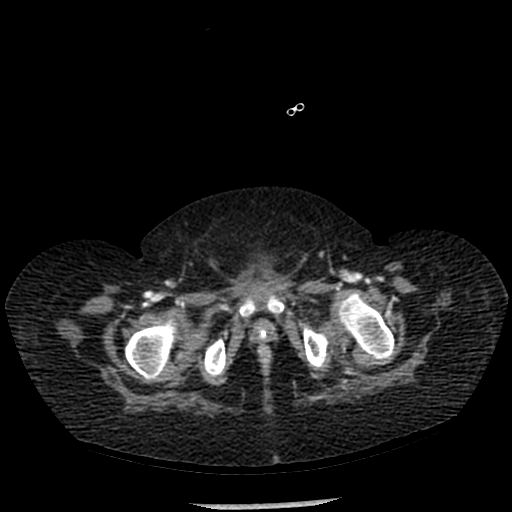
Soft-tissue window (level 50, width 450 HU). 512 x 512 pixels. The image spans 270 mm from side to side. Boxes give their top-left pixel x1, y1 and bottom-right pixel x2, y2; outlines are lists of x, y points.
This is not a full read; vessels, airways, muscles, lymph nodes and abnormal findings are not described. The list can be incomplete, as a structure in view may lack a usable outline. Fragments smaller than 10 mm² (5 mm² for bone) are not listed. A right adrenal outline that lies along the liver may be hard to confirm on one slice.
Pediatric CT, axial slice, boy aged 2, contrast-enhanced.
Structures:
[{"structure": "upper right femur", "location": ["x1=125 y1=326 x2=173 y2=380"], "area": "area 5.4 cm²"},
{"structure": "upper left femur", "location": ["outline [353, 293, 357, 293, 370, 308, 379, 313, 392, 333, 394, 346, 389, 357, 375, 359, 372, 354, 366, 352, 339, 318, 338, 309, 340, 304, 347, 296]"], "area": "area 6.1 cm²"},
{"structure": "remaining bones", "location": ["x1=166 y1=318 x2=177 y2=330", "x1=204 y1=340 x2=225 y2=374", "x1=240 y1=301 x2=254 y2=316", "x1=268 y1=298 x2=283 y2=314", "x1=303 y1=329 x2=327 y2=366"]},
{"structure": "body surface (skin)", "location": ["outline [271, 184, 301, 188, 329, 200, 378, 238, 410, 229, 442, 230, 467, 240, 486, 256, 505, 286, 507, 304, 489, 359, 462, 406, 434, 427, 364, 451, 320, 461, 269, 467, 208, 467, 161, 461, 109, 450, 77, 437, 40, 393, 12, 332, 6, 300, 22, 269, 44, 250, 72, 240, 96, 239, 133, 248, 162, 220, 195, 200, 229, 189]"]}]